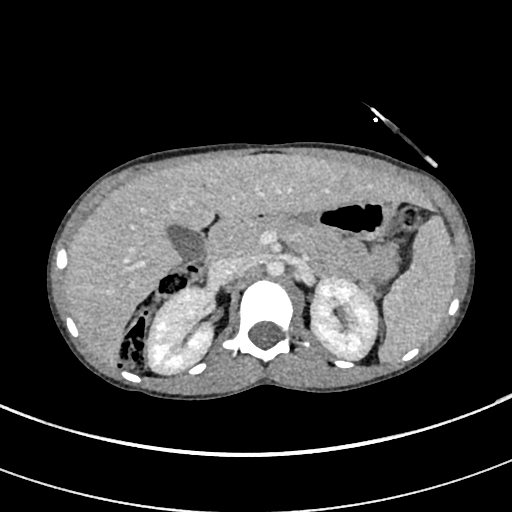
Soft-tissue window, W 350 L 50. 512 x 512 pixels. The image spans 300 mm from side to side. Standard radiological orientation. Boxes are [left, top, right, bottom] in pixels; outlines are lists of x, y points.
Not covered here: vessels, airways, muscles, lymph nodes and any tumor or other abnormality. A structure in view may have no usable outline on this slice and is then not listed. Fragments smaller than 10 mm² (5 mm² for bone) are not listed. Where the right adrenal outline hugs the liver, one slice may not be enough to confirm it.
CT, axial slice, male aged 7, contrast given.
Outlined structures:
The liver is at outline 263,154 307,156 377,170 416,188 436,210 408,202 358,200 308,211 260,211 246,217 225,217 217,211 203,227 179,220 168,221 163,226 163,236 180,262 132,311 121,335 116,367 99,359 78,330 66,287 70,250 87,218 116,189 146,174 196,162; 87.4 cm². The large intestine is at outline 185,264 199,265 203,270 203,274 180,291 162,298 155,305 145,331 145,370 132,372 120,369 119,356 122,339 135,309 166,275; outline 408,205 415,208 421,216 421,221 414,228 408,231 398,229 396,227 396,221 400,209; 11.0 cm². Right kidney: outline 191,288 206,288 214,296 213,310 199,320 211,324 211,342 205,354 189,367 170,374 157,373 150,368 147,357 152,322 165,302; 15.3 cm². Gallbladder at outline 171,222 188,224 202,232 206,240 206,251 205,255 200,260 184,260 179,257 172,249 165,235 165,228; 4.3 cm². The duodenum is at outline 224,219 238,219 240,220 240,222 236,224 224,225 220,229 218,234 218,244 221,251 221,255 215,261 210,263 208,261 209,231 217,221; 2.0 cm². The pancreas is at outline 274,219 290,219 296,221 298,225 295,231 289,236 285,236 275,230 263,231 259,235 259,242 267,246 267,251 265,252 236,256 225,256 223,254 219,237 224,227 238,225 249,221 268,221; [358, 281, 380, 299]; 7.1 cm². The spinal canal is at outline 261,322 269,322 273,324 278,330 278,337 276,342 267,348 257,346 252,341 251,338 251,331 253,327. Stomach at [253, 213, 274, 220]; outline 358,202 378,202 387,205 393,216 394,222 392,228 382,237 369,239 327,227 310,219 319,210; 8.2 cm². Small intestine: outline 303,223 315,224 344,237 356,238 369,251 374,244 386,242 396,244 400,257 398,269 383,283 366,279 351,280 335,275 319,277 314,274 309,264 309,256 297,252 292,246; 14.2 cm². Left kidney at outline 328,277 352,282 369,296 376,307 377,332 368,351 359,359 348,360 331,353 312,331 311,306 315,289 322,279; 15.1 cm². The spleen is at outline 433,216 442,220 453,252 454,281 448,305 427,338 401,355 382,361 378,353 386,335 383,299 393,282 409,268 416,235; 22.3 cm². The bones are at [57, 250, 66, 268]; [67, 318, 77, 336]; [122, 372, 140, 382]; [189, 363, 205, 374]; outline 262,280 277,284 284,290 292,309 287,329 273,321 262,320 256,322 247,331 250,341 264,351 287,339 289,350 286,353 280,352 267,360 242,352 239,347 234,350 223,345 224,342 233,340 239,331 240,306 244,293 250,286; [336, 360, 352, 368]; [403, 349, 418, 360]; [449, 299, 458, 314]. Skin surface: outline 237,142 330,142 358,146 421,166 436,176 461,207 475,253 469,304 450,338 427,359 396,377 356,389 328,393 260,385 216,399 163,399 117,387 86,367 58,329 46,286 50,246 69,208 101,176 139,156 175,148.